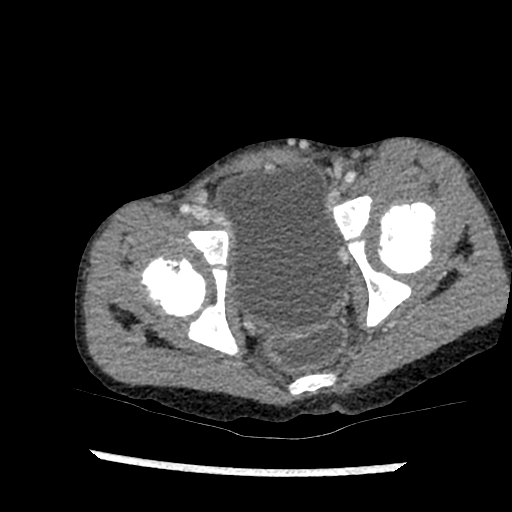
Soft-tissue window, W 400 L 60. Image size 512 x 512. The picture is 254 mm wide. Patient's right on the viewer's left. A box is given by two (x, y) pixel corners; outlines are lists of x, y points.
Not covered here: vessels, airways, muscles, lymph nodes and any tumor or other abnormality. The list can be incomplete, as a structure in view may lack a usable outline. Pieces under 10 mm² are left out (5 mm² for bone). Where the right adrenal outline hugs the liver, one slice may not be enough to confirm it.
CT, axial slice, 9 y, boy, contrast-enhanced.
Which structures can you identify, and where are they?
[{"structure": "head of the right femur", "location": ["outline (159, 255) (175, 261) (185, 257) (190, 265) (202, 275) (205, 281) (205, 295) (200, 306) (194, 312) (182, 316) (172, 316) (160, 309) (150, 298) (142, 283) (142, 274) (147, 265)"], "area": "area 7.2 cm²"},
{"structure": "bladder", "location": ["outline (294, 164) (314, 166) (325, 178) (331, 216) (346, 267) (347, 295) (338, 313) (323, 325) (280, 333) (254, 325) (238, 308) (232, 281) (230, 226) (215, 204) (215, 195) (224, 180) (237, 174)"], "area": "area 42.5 cm²"},
{"structure": "rectum", "location": ["outline (335, 319) (342, 319) (346, 323) (348, 342) (342, 355) (329, 366) (309, 373) (285, 375) (267, 361) (263, 342) (268, 336) (308, 332) (321, 328)"], "area": "area 8.1 cm²"},
{"structure": "head of the left femur", "location": ["outline (411, 202) (424, 202) (436, 213) (435, 230) (431, 239) (433, 256) (430, 261) (418, 269) (397, 272) (383, 263) (379, 257) (380, 221) (391, 206)"], "area": "area 8.5 cm²"},
{"structure": "remaining bones", "location": ["outline (205, 230) (222, 230) (227, 233) (227, 255) (224, 264) (212, 264) (208, 262) (203, 252) (195, 246) (188, 236) (190, 232)", "outline (215, 268) (224, 270) (227, 274) (224, 312) (227, 326) (237, 347) (237, 350) (232, 354) (195, 341) (188, 335) (191, 323) (195, 321) (206, 308) (213, 306) (217, 302) (216, 281) (212, 272)", "outline (316, 374) (330, 374) (334, 378) (333, 382) (329, 385) (321, 386) (312, 391) (305, 390) (300, 393) (292, 393) (290, 387) (294, 382) (305, 376)", "outline (362, 196) (368, 196) (371, 199) (367, 222) (359, 235) (353, 238) (346, 239) (334, 218) (334, 207) (349, 200)", "outline (355, 241) (362, 241) (364, 243) (366, 260) (374, 271) (383, 273) (392, 279) (405, 284) (410, 289) (410, 294) (375, 325) (368, 325) (367, 323) (369, 304) (368, 287) (360, 267) (348, 248) (348, 245)"]},
{"structure": "body surface (skin)", "location": ["outline (395, 137) (429, 140) (461, 157) (479, 180) (510, 234) (510, 302) (494, 341) (485, 350) (372, 411) (351, 415) (306, 415) (275, 422) (251, 419) (216, 421) (189, 415) (115, 393) (92, 374) (75, 339) (76, 280) (90, 238) (114, 211) (139, 198) (175, 188) (219, 158) (249, 144) (301, 138) (354, 146)"]}]